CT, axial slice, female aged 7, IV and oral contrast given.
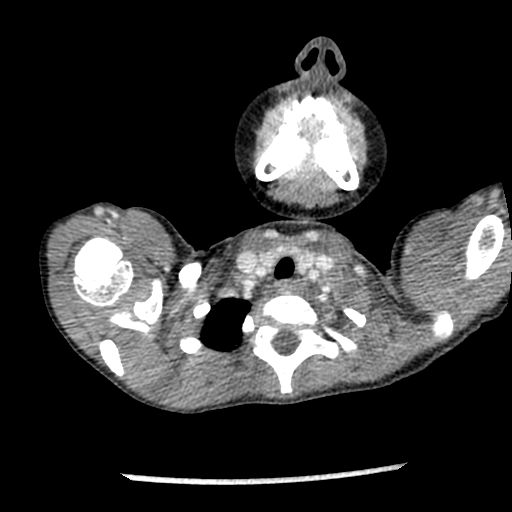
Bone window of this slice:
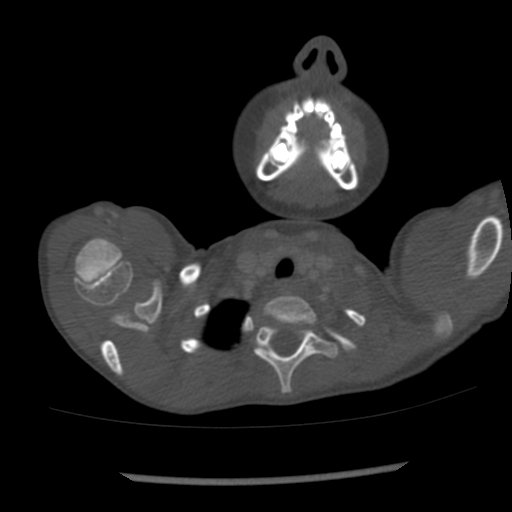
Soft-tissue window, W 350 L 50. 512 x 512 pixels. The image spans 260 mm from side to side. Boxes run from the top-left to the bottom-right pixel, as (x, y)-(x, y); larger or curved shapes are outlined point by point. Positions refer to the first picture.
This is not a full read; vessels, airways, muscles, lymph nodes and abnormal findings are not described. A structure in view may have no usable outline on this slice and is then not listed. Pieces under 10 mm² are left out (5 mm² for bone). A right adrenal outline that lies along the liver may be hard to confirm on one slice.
Structures:
Spinal canal: (275, 333)-(297, 353)
Right lung: (199, 297)-(251, 351)
Esophagus: (275, 278)-(298, 293)
Skeleton: outline (98, 237) (106, 239) (119, 248) (122, 254) (119, 260) (128, 262) (133, 274) (127, 290) (109, 305) (95, 305) (79, 297) (76, 294) (74, 283) (74, 278) (77, 275) (74, 268) (76, 256) (87, 242); outline (107, 339) (111, 340) (118, 350) (120, 362) (123, 369) (123, 373) (121, 375) (118, 375) (113, 371) (105, 362) (101, 355) (99, 345) (101, 342); outline (122, 312) (128, 313) (130, 315) (129, 318) (132, 321) (143, 322) (149, 327) (149, 329) (146, 332) (144, 332) (134, 328) (123, 327) (111, 321) (112, 316); outline (155, 280) (159, 281) (161, 287) (161, 311) (156, 320) (150, 324) (144, 319) (140, 319) (134, 313) (133, 307) (137, 301) (143, 302) (150, 297) (152, 294) (152, 283); (179, 263)-(200, 291); (180, 337)-(200, 353); (193, 302)-(209, 318); (243, 316)-(254, 331); outline (265, 325) (277, 329) (269, 343) (274, 351) (281, 356) (291, 355) (296, 350) (301, 342) (301, 334) (299, 331) (305, 329) (310, 329) (322, 339) (334, 343) (337, 346) (338, 353) (334, 357) (320, 353) (312, 354) (305, 358) (292, 372) (290, 380) (291, 391) (283, 393) (281, 391) (278, 375) (273, 367) (253, 351) (256, 346) (255, 336) (257, 331) (261, 326); outline (307, 96) (328, 101) (334, 107) (336, 119) (345, 126) (346, 141) (355, 156) (352, 160) (358, 176) (358, 184) (354, 189) (340, 187) (310, 160) (314, 156) (311, 152) (305, 156) (301, 165) (272, 180) (264, 181) (256, 176) (255, 168) (259, 158) (282, 123) (282, 109) (290, 106) (294, 100) (300, 103); (263, 295)-(316, 324); (326, 328)-(356, 351); (344, 308)-(365, 326); (434, 313)-(452, 335); (466, 215)-(504, 279)
Outer skin contour: outline (318, 41) (327, 42) (335, 50) (347, 85) (375, 114) (387, 145) (381, 179) (370, 194) (341, 219) (342, 231) (366, 257) (382, 262) (400, 230) (417, 215) (452, 204) (480, 188) (497, 188) (510, 210) (510, 299) (494, 319) (448, 353) (421, 371) (384, 387) (298, 403) (240, 405) (194, 414) (173, 413) (146, 405) (123, 392) (88, 364) (55, 326) (41, 288) (39, 250) (42, 237) (58, 218) (97, 203) (152, 210) (199, 246) (218, 242) (259, 222) (263, 211) (243, 182) (234, 158) (236, 127) (247, 105) (259, 93) (287, 78) (307, 49)